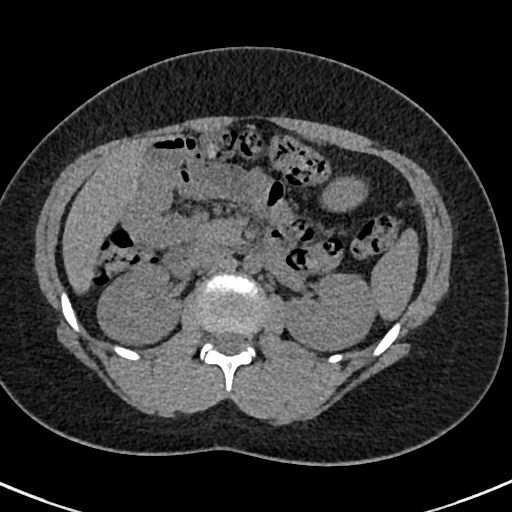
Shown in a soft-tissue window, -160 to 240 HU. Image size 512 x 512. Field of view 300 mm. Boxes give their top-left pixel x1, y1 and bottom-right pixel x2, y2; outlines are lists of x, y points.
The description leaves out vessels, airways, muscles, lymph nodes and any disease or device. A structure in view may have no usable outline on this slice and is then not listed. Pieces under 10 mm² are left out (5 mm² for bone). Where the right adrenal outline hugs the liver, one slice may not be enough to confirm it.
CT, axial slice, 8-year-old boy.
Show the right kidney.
Outline [148, 264, 160, 265, 166, 269, 169, 275, 168, 293, 179, 302, 179, 319, 166, 335, 152, 343, 132, 345, 116, 341, 107, 336, 98, 323, 96, 307, 99, 298, 119, 276].
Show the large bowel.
Outline [118, 225, 123, 226, 127, 230, 136, 244, 159, 256, 159, 261, 144, 261, 134, 264, 117, 273, 103, 286, 94, 287, 92, 285, 92, 280, 100, 249, 110, 232]; outline [248, 123, 255, 123, 259, 127, 268, 144, 277, 134, 285, 133, 321, 152, 329, 160, 331, 175, 314, 186, 298, 187, 288, 183, 263, 155, 254, 161, 235, 154, 230, 161, 213, 160, 207, 158, 207, 154, 197, 143, 198, 134, 202, 132, 212, 133, 229, 127, 238, 128]; x1=284 y1=216 x2=344 y2=274; x1=349 y1=213 x2=399 y2=260.
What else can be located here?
- Vertebral canal: x1=215 y1=331 x2=247 y2=355
- Liver: outline [133, 146, 139, 147, 133, 185, 99, 245, 89, 284, 85, 290, 78, 291, 68, 277, 63, 260, 62, 241, 68, 215, 97, 167, 110, 156]
- Spleen: outline [408, 228, 415, 232, 417, 239, 417, 265, 413, 287, 401, 313, 395, 319, 387, 321, 381, 314, 376, 302, 372, 272, 380, 258]
- Stomach: x1=320 y1=176 x2=367 y2=211
- Pancreas: x1=200 y1=219 x2=242 y2=245
- Duodenum: outline [197, 240, 202, 240, 212, 245, 225, 248, 227, 250, 224, 251, 214, 247, 195, 247, 189, 256, 183, 262, 177, 265, 167, 266, 163, 262, 163, 256, 170, 249]
- Small bowel: outline [178, 134, 190, 135, 210, 162, 235, 164, 244, 169, 262, 167, 278, 178, 285, 185, 286, 198, 294, 207, 293, 215, 283, 222, 283, 229, 293, 243, 282, 249, 266, 248, 261, 238, 259, 219, 251, 209, 229, 199, 198, 200, 181, 194, 173, 196, 172, 211, 184, 216, 200, 207, 209, 215, 200, 225, 196, 239, 157, 249, 134, 238, 119, 218, 136, 184, 143, 148, 154, 138]
- Left kidney: outline [331, 273, 352, 273, 363, 279, 372, 295, 374, 316, 369, 329, 356, 343, 342, 349, 314, 349, 291, 334, 287, 327, 285, 306, 293, 299, 313, 298, 323, 277]
- Bone: x1=62 y1=296 x2=76 y2=327; x1=117 y1=348 x2=137 y2=359; outline [207, 344, 219, 353, 226, 356, 234, 356, 248, 349, 251, 349, 253, 351, 253, 355, 250, 361, 247, 363, 240, 364, 234, 370, 231, 385, 229, 388, 226, 386, 226, 378, 222, 368, 217, 364, 207, 363, 201, 357, 201, 351, 203, 347]; x1=208 y1=276 x2=253 y2=292; x1=331 y1=356 x2=339 y2=361; x1=375 y1=326 x2=398 y2=353
- Body surface (skin): outline [231, 46, 267, 46, 308, 52, 343, 62, 389, 84, 419, 105, 448, 133, 471, 164, 489, 198, 510, 269, 510, 332, 495, 377, 478, 404, 453, 428, 417, 449, 380, 461, 336, 466, 284, 463, 229, 451, 180, 455, 116, 453, 82, 445, 54, 433, 30, 417, 1, 390, 1, 190, 55, 126, 105, 87, 136, 70, 173, 56]